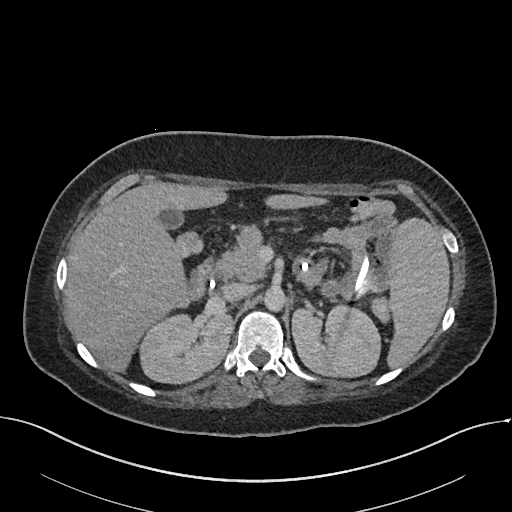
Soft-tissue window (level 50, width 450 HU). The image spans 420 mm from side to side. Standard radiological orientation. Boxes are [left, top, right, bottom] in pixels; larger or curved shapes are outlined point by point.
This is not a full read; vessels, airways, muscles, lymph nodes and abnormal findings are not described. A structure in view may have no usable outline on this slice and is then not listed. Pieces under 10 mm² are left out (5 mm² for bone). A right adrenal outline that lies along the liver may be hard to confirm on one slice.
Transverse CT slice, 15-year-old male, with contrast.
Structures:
[{"structure": "spinal canal", "location": ["outline 257,350 263,350 267,352 270,356 266,363 261,367 255,365 249,359 249,355"]},
{"structure": "liver", "location": ["outline 143,185 218,189 225,192 227,198 212,206 193,209 166,206 157,212 156,222 169,234 179,257 186,280 185,290 171,309 143,332 125,369 115,370 101,363 70,329 66,314 70,259 80,235 93,218 122,194", "outline 281,194 304,195 325,198 329,200 326,203 294,209 277,209 269,206 266,203 266,198 273,195"]},
{"structure": "gallbladder", "location": ["outline 166,208 175,208 183,214 184,220 180,226 173,229 169,229 159,223 157,218 158,214 160,211"]},
{"structure": "spleen", "location": ["outline 412,217 426,221 439,234 448,263 448,294 443,313 422,346 405,363 391,368 387,361 394,334 394,317 389,306 390,255 398,227"]},
{"structure": "pancreas", "location": ["outline 249,224 255,224 261,229 262,240 257,257 268,266 265,278 260,281 252,282 228,282 223,274 213,274 214,267 221,256 234,247 238,232"]},
{"structure": "duodenum", "location": ["outline 218,275 221,275 223,277 225,285 220,295 213,297 208,293 208,280 211,277"]},
{"structure": "small intestine", "location": ["outline 300,251 305,251 307,256 314,262 317,262 322,258 328,256 328,266 326,273 310,291 299,280 293,271 294,257", "outline 386,216 393,216 397,221 389,251 387,288 381,293 368,293 363,299 362,308 348,303 335,304 328,301 322,294 322,286 331,279 341,280 349,272 353,252 336,243 314,241 312,236 329,227 341,228 370,218 with a hole 369,237 376,239 374,253 379,263 365,250 365,242"]},
{"structure": "large intestine", "location": ["outline 187,230 193,230 197,232 202,237 203,244 201,249 196,254 192,254 183,259 178,252 175,242 176,238 181,233", "outline 209,255 215,256 215,261 211,273 205,280 206,296 202,299 193,301 188,308 177,308 176,306 186,293 187,277 190,271 194,267 199,265", "outline 356,195 370,196 389,200 393,202 396,206 394,211 388,215 376,215 355,221 350,219 352,213 348,207 348,201 351,197", "outline 378,296 386,297 386,303 390,312 390,321 386,325 383,325 381,323 371,308 372,300"]},
{"structure": "right kidney", "location": ["outline 177,314 186,314 191,318 191,325 181,341 184,351 189,351 195,346 205,325 219,314 228,314 232,320 229,345 222,360 207,374 186,383 157,382 144,373 139,347 153,327"]},
{"structure": "left kidney", "location": ["outline 339,305 362,311 379,332 379,359 374,369 365,375 329,377 318,374 305,366 296,349 292,333 294,312 301,308 312,313 315,331 320,337 326,338 328,314"]},
{"structure": "skeleton", "location": ["outline 62,260 65,262 66,276 63,285 60,287 57,282 56,274 58,266", "outline 80,343 93,358 96,364 94,366 88,363 80,355 78,351 78,344", "outline 132,383 142,385 151,389 154,395 146,395 140,393 130,385", "outline 254,312 268,314 277,321 282,333 281,351 283,352 287,348 291,352 299,370 312,379 307,379 293,372 284,361 283,353 277,359 285,370 283,375 279,375 274,369 265,370 263,368 270,360 271,355 259,342 253,346 247,357 257,368 256,370 248,369 243,375 238,375 236,373 238,369 236,362 229,368 226,368 226,358 238,344 240,325 248,315", "outline 399,368 400,371 390,380 379,384 376,383 383,375", "outline 450,308 453,310 454,314 453,321 447,328 444,329 442,326 442,322 446,312", "outline 450,234 455,239 455,243 457,245 456,251 451,251 444,241 444,236 448,236"]},
{"structure": "outer skin contour", "location": ["outline 172,130 366,138 400,148 434,168 469,207 491,260 497,309 493,332 481,354 458,377 426,401 402,413 354,427 316,427 266,437 172,433 125,421 75,395 32,360 24,341 24,295 40,233 60,193 91,162 123,142"]}]